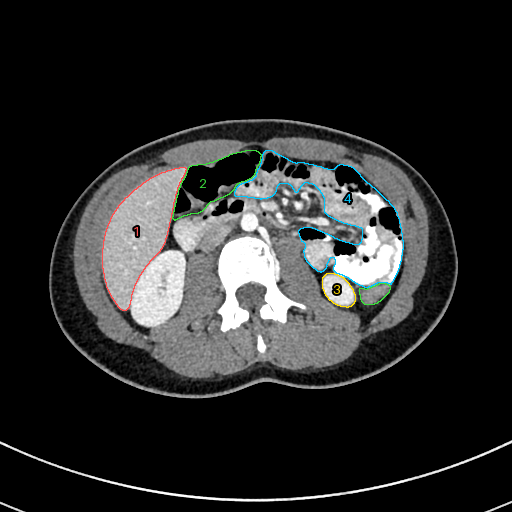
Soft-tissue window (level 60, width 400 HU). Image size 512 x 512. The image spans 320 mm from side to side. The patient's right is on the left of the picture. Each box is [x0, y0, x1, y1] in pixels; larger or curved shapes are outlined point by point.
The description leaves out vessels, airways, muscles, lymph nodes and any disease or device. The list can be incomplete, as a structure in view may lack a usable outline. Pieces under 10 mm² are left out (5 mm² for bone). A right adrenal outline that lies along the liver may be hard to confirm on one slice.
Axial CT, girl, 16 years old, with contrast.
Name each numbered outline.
1: liver
2: large intestine
3: left kidney
4: small intestine
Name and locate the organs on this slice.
Liver: outline 179,167 186,170 177,188 165,242 139,276 129,307 122,310 106,287 102,268 107,225 118,205 134,189 161,172
Right kidney: outline 173,249 180,250 185,256 181,302 175,313 164,323 153,327 141,325 131,314 132,298 136,286 149,264 161,253
Large intestine: outline 245,150 256,150 261,154 259,164 251,178 238,183 229,194 211,201 202,211 184,215 175,220 172,218 178,189 189,166 205,164; [359, 283, 390, 304]
Duodenum: outline 225,198 247,198 253,200 275,221 282,225 283,228 278,227 254,209 248,208 244,209 233,219 212,224 207,228 198,244 191,251 184,251 174,236 174,225 186,216 202,214 219,200
Small intestine: outline 265,150 272,150 296,163 328,169 339,164 351,166 389,201 397,212 403,240 401,261 391,284 359,285 333,270 333,257 321,272 306,261 305,244 298,233 300,228 312,227 353,244 358,244 362,238 360,227 338,221 324,212 324,198 313,184 305,182 295,192 289,184 280,183 272,196 261,199 234,195 239,184 256,175
Spinal canal: [236, 282, 266, 308]
Left kidney: [322, 273, 355, 307]
Bones: outline 246,236 257,238 267,248 275,283 280,292 305,307 291,305 286,311 284,322 271,318 264,319 260,315 260,309 267,303 264,299 267,289 259,282 249,281 235,291 238,306 247,311 248,318 237,327 222,331 222,316 218,310 226,299 226,292 218,272 219,257 228,242; [257, 335, 265, 352]
Skin surface: outline 251,118 296,120 341,130 375,142 409,164 433,190 451,226 457,275 449,304 428,335 403,358 379,373 345,385 308,389 266,382 212,397 175,397 125,383 82,354 67,338 54,315 49,271 62,223 90,184 128,152 194,126